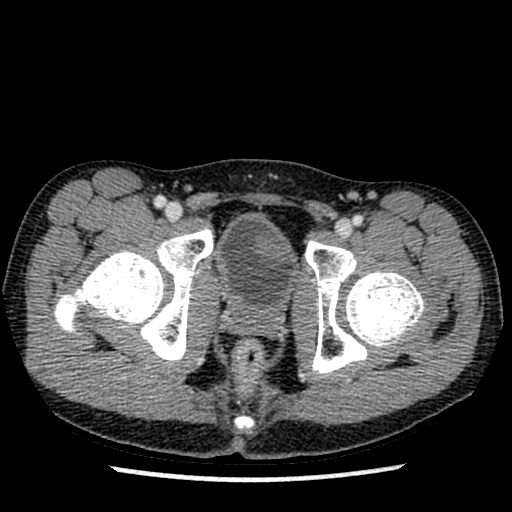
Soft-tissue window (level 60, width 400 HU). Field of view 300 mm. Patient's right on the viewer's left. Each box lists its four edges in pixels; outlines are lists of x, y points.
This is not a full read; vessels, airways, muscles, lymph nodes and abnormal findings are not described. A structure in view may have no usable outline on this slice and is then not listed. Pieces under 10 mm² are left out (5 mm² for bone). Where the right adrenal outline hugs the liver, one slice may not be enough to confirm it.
Axial CT, male aged 12, with intravenous and oral contrast.
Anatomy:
[{"structure": "right proximal femur", "location": ["outline (123, 252) (145, 258) (158, 270) (163, 288) (155, 311) (147, 319) (131, 325) (102, 315) (86, 302) (81, 302) (73, 311) (70, 330) (64, 330) (55, 316) (58, 300) (64, 294) (77, 290) (110, 256)"]},
{"structure": "urinary bladder", "location": ["outline (249, 212) (258, 213) (273, 223) (289, 240) (297, 260) (297, 276) (281, 322) (240, 324) (230, 314) (216, 246) (226, 227)"]},
{"structure": "rectum", "location": ["left=231, top=338, right=264, bottom=402"]},
{"structure": "left proximal femur", "location": ["outline (382, 272) (395, 274) (407, 280) (419, 295) (423, 311) (405, 334) (393, 342) (378, 346) (357, 334) (348, 318) (347, 301) (353, 287) (360, 280) (368, 275)"]},
{"structure": "other bones", "location": ["outline (204, 229) (211, 232) (213, 246) (211, 252) (196, 263) (194, 274) (190, 277) (186, 350) (179, 359) (167, 360) (160, 357) (140, 333) (144, 325) (172, 300) (174, 293) (174, 276) (159, 260) (157, 250) (165, 241)", "left=235, top=416, right=253, bottom=427", "outline (311, 240) (347, 250) (356, 261) (354, 270) (339, 283) (334, 317) (338, 326) (361, 344) (367, 352) (365, 359) (351, 361) (325, 373) (320, 373) (312, 367) (318, 344) (317, 289) (319, 286) (316, 273) (305, 257) (308, 242)"]},
{"structure": "skin surface", "location": ["outline (234, 158) (298, 162) (355, 180) (417, 182) (438, 188) (463, 205) (481, 228) (491, 248) (502, 304) (501, 325) (493, 349) (477, 383) (464, 399) (442, 413) (376, 443) (331, 455) (278, 461) (255, 461) (234, 456) (191, 459) (152, 453) (86, 433) (55, 413) (25, 366) (1, 297) (1, 277) (22, 218) (36, 194) (59, 172) (88, 161) (122, 160) (171, 170)"]}]